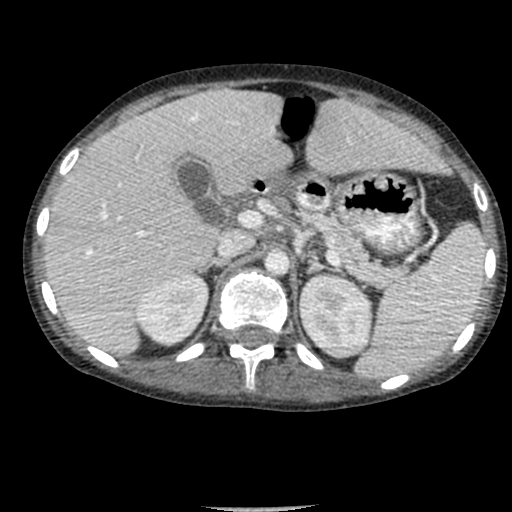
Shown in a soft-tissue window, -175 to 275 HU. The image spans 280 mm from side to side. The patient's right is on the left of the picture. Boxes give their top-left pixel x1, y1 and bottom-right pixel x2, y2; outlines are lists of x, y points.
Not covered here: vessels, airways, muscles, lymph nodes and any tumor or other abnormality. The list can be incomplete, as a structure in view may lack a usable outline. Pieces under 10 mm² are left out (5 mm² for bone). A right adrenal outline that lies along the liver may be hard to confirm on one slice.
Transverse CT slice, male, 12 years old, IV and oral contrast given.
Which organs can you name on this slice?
Liver, right kidney, gallbladder, vertebral canal, stomach, large bowel, left kidney, pancreas and spleen.
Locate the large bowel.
At x1=282 y1=96 x2=316 y2=142; area 3.7 cm².
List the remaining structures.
Liver: outline [213, 90, 251, 90, 281, 96, 283, 106, 278, 134, 291, 151, 292, 160, 279, 171, 259, 175, 247, 186, 224, 193, 216, 187, 212, 168, 206, 159, 197, 155, 180, 157, 173, 166, 177, 188, 196, 218, 218, 231, 211, 258, 195, 271, 152, 282, 139, 291, 134, 302, 139, 344, 132, 354, 121, 355, 102, 349, 71, 328, 50, 280, 46, 240, 54, 201, 87, 149, 104, 135, 170, 102]; outline [326, 99, 363, 107, 413, 132, 450, 164, 452, 173, 369, 167, 335, 177, 319, 175, 307, 164, 305, 147, 319, 106]; area 124.5 cm²
Right kidney: outline [179, 275, 196, 275, 202, 278, 207, 285, 207, 299, 196, 326, 180, 341, 163, 345, 141, 329, 137, 319, 138, 300, 149, 286]; area 11.4 cm²
Gallbladder: x1=177 y1=158 x2=229 y2=227; area 6.7 cm²
Vertebral canal: x1=238 y1=327 x2=262 y2=347
Stomach: outline [374, 172, 402, 176, 417, 193, 422, 236, 414, 246, 398, 254, 374, 251, 331, 212, 311, 209, 288, 197, 253, 189, 257, 179, 291, 182, 302, 176, 316, 175, 335, 185]; area 22.6 cm²
Left kidney: outline [323, 272, 339, 274, 352, 280, 363, 289, 372, 304, 372, 325, 367, 344, 359, 353, 346, 358, 322, 351, 301, 324, 300, 296, 304, 285, 310, 278]; area 14.9 cm²
Pancreas: outline [313, 213, 330, 216, 340, 222, 360, 242, 367, 259, 371, 263, 379, 266, 409, 266, 409, 270, 386, 283, 381, 289, 373, 287, 350, 270, 332, 243, 313, 226]; area 7.0 cm²
Spleen: outline [464, 221, 473, 222, 484, 241, 479, 292, 465, 323, 439, 355, 418, 367, 384, 377, 356, 374, 354, 366, 370, 341, 384, 289, 421, 267, 456, 225]; area 33.0 cm²
Bone: x1=36 y1=208 x2=48 y2=235; x1=42 y1=282 x2=57 y2=313; x1=60 y1=149 x2=78 y2=174; x1=88 y1=346 x2=117 y2=367; x1=177 y1=344 x2=203 y2=361; outline [252, 271, 273, 279, 282, 289, 287, 313, 277, 332, 258, 323, 245, 323, 233, 329, 226, 328, 219, 320, 222, 312, 220, 298, 224, 286, 230, 278, 240, 273]; outline [233, 344, 240, 344, 247, 350, 255, 350, 260, 346, 266, 344, 270, 344, 273, 348, 273, 355, 270, 358, 263, 358, 257, 363, 253, 375, 252, 388, 247, 386, 247, 375, 245, 368, 246, 366, 244, 360, 241, 357, 233, 357, 230, 354, 230, 347]; x1=298 y1=344 x2=322 y2=369; x1=382 y1=374 x2=408 y2=389; x1=453 y1=324 x2=474 y2=351; x1=474 y1=184 x2=487 y2=210; x1=484 y1=249 x2=495 y2=277
Body surface (skin): outline [241, 63, 325, 66, 386, 84, 435, 113, 479, 167, 501, 213, 510, 249, 510, 278, 489, 335, 473, 359, 454, 377, 401, 397, 344, 409, 292, 412, 206, 407, 151, 398, 88, 375, 65, 361, 50, 344, 27, 296, 22, 248, 32, 201, 53, 160, 90, 120, 135, 86, 181, 70]